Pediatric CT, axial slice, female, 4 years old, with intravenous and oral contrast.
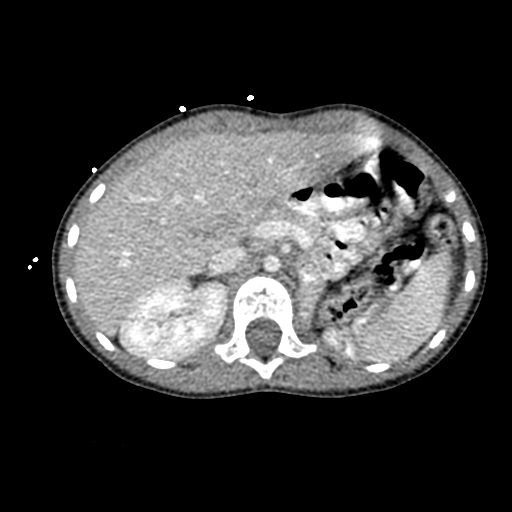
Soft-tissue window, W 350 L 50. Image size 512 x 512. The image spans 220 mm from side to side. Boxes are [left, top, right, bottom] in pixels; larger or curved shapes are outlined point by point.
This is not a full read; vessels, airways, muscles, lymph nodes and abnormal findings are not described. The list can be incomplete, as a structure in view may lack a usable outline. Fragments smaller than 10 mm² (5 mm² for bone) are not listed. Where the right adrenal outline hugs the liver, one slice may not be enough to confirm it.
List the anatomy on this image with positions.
Spinal canal: [246, 319, 279, 354]. Liver at outline 292,129 361,133 379,138 381,143 333,173 290,190 257,214 243,231 247,259 236,271 217,275 191,273 154,283 127,306 113,337 98,329 84,308 75,262 81,234 107,193 138,166 191,134 251,134. Spleen: outline 442,250 449,258 450,273 443,314 438,325 402,358 391,362 372,359 362,342 364,325 405,287 432,254. Stomach at outline 365,164 375,170 383,185 383,198 373,207 340,217 318,219 295,211 284,201 284,197 294,190. Pancreas: outline 275,209 289,210 316,222 321,227 321,234 316,238 308,231 287,221 266,221 256,227 255,233 258,239 271,239 274,245 273,251 266,254 251,253 246,246 246,237 250,226 261,215. Small intestine: outline 390,191 401,210 401,228 424,242 428,252 421,264 360,327 359,339 366,360 350,361 333,353 321,338 328,329 350,322 369,304 375,293 374,276 360,263 336,280 306,280 297,273 296,260 319,240 330,223 375,208. Large intestine: outline 363,272 367,272 370,275 373,284 373,292 368,301 349,319 334,325 319,327 317,325 317,314 324,300 337,288; outline 381,148 387,148 407,158 417,165 426,175 431,187 431,199 426,212 420,218 413,219 407,215 404,209 401,189 385,179 380,173 376,156; [424, 211, 457, 247]. Right kidney at outline 181,278 187,278 192,288 207,280 216,280 224,286 226,310 213,338 201,349 178,358 143,358 130,353 119,338 120,326 130,307 152,288. Bones at [66, 278, 76, 301]; [68, 225, 79, 246]; [90, 184, 104, 202]; [96, 332, 113, 350]; [148, 359, 174, 368]; outline 258,276 271,278 285,289 290,299 291,324 295,335 303,345 315,346 314,351 299,357 288,356 278,349 282,330 274,319 267,315 260,315 250,320 244,331 249,349 244,357 264,365 276,358 282,360 268,378 262,377 253,367 240,361 240,358 228,362 215,351 217,345 226,344 233,336 235,328 233,307 238,290 248,280; [367, 363, 388, 372]; [430, 330, 444, 347]; [447, 194, 453, 201]; [462, 222, 474, 241]; [465, 271, 474, 291]. The skin surface is at outline 333,103 370,108 415,134 457,177 481,220 487,246 487,272 481,299 463,334 437,364 405,383 362,395 310,397 252,393 196,399 167,395 130,383 110,371 80,344 58,307 52,282 51,254 66,208 82,184 103,162 144,131 188,108 239,104 287,111.